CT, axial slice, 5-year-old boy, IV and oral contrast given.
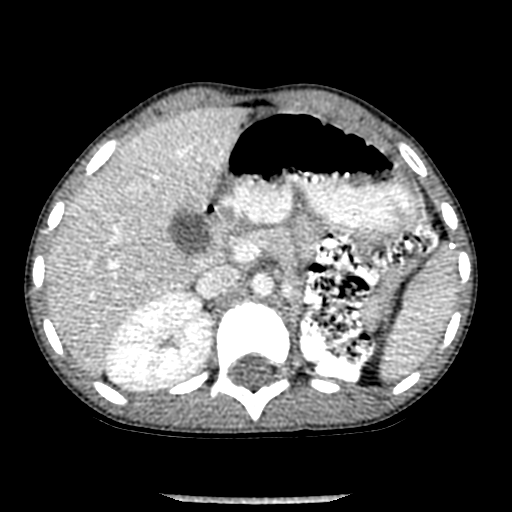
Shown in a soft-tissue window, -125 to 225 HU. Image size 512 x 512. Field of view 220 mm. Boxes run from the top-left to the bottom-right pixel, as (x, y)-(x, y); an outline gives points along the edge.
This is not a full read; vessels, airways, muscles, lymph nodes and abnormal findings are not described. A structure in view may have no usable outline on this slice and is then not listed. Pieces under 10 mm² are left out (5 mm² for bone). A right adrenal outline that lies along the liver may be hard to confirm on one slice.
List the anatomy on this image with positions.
- Spinal canal: outline (249, 353) (259, 354) (266, 358) (271, 364) (271, 377) (261, 385) (252, 386) (240, 383) (232, 375) (232, 368) (235, 362) (243, 355)
- Liver: outline (222, 105) (246, 106) (251, 110) (233, 129) (219, 184) (199, 209) (177, 209) (168, 223) (173, 250) (189, 262) (192, 281) (182, 287) (156, 292) (127, 312) (107, 338) (100, 375) (92, 378) (81, 368) (61, 338) (46, 297) (48, 253) (64, 212) (87, 180) (140, 133) (178, 112)
- Gallbladder: outline (180, 211) (192, 212) (200, 216) (209, 232) (210, 244) (208, 249) (194, 259) (189, 259) (182, 256) (174, 247) (170, 237) (171, 221) (175, 214)
- Spleen: outline (444, 244) (452, 246) (455, 251) (458, 280) (455, 303) (429, 355) (406, 376) (386, 384) (379, 376) (380, 362) (386, 338) (402, 307) (406, 288) (426, 261)
- Stomach: outline (286, 108) (336, 120) (382, 147) (416, 184) (425, 204) (427, 220) (410, 221) (374, 245) (364, 247) (341, 231) (313, 218) (295, 186) (292, 187) (293, 208) (280, 224) (253, 224) (234, 215) (224, 200) (223, 179) (236, 129) (242, 121)
- Pancreas: outline (281, 227) (285, 227) (291, 234) (295, 249) (296, 294) (294, 297) (290, 296) (288, 284) (283, 278) (282, 271) (278, 263) (272, 257) (262, 255) (260, 250) (252, 242) (246, 238) (240, 237) (242, 234) (248, 232)
- Duodenum: outline (214, 196) (217, 196) (220, 199) (224, 209) (234, 220) (234, 225) (225, 241) (223, 252) (219, 258) (200, 273) (195, 275) (192, 271) (195, 262) (209, 250) (212, 242) (211, 231) (202, 210) (205, 203)
- Small intestine: outline (300, 210) (302, 210) (313, 220) (323, 226) (323, 230) (309, 258) (304, 265) (301, 265) (299, 262) (298, 249) (292, 230) (292, 220) (295, 214); outline (408, 260) (414, 260) (415, 264) (401, 283) (395, 303) (387, 321) (381, 329) (378, 331) (372, 331) (368, 327) (364, 318) (368, 302) (382, 276) (388, 270)
- Large intestine: outline (410, 224) (432, 225) (439, 232) (439, 241) (430, 253) (401, 259) (379, 275) (363, 311) (363, 322) (376, 344) (360, 368) (358, 380) (340, 381) (318, 373) (316, 365) (302, 357) (298, 330) (306, 268) (323, 234) (335, 232) (363, 250) (369, 250)
- Right kidney: outline (178, 290) (194, 293) (212, 318) (211, 351) (207, 361) (190, 377) (160, 390) (135, 392) (116, 385) (105, 368) (106, 351) (113, 332) (144, 304)
- Bones: (32, 256)-(44, 286); (43, 319)-(62, 353); (48, 202)-(64, 229); (86, 141)-(115, 175); (94, 382)-(125, 404); (170, 373)-(206, 394); outline (243, 302) (262, 304) (273, 309) (288, 332) (289, 340) (287, 354) (281, 362) (272, 362) (258, 352) (249, 352) (237, 358) (226, 369) (227, 379) (253, 394) (281, 380) (287, 382) (284, 389) (267, 401) (256, 419) (233, 396) (220, 391) (213, 396) (211, 394) (220, 373) (217, 350) (219, 324) (228, 310); (312, 379)-(338, 393); (394, 372)-(419, 393); (400, 144)-(426, 176); (441, 203)-(457, 228); (444, 313)-(460, 345); (458, 252)-(470, 282)
- Skin surface: outline (198, 81) (249, 87) (311, 83) (352, 94) (403, 127) (426, 151) (449, 185) (464, 213) (475, 249) (475, 306) (462, 345) (448, 369) (423, 396) (400, 413) (371, 425) (327, 431) (194, 434) (145, 429) (114, 421) (87, 406) (62, 383) (44, 358) (28, 320) (24, 273) (32, 234) (47, 198) (82, 151) (120, 116) (157, 92)